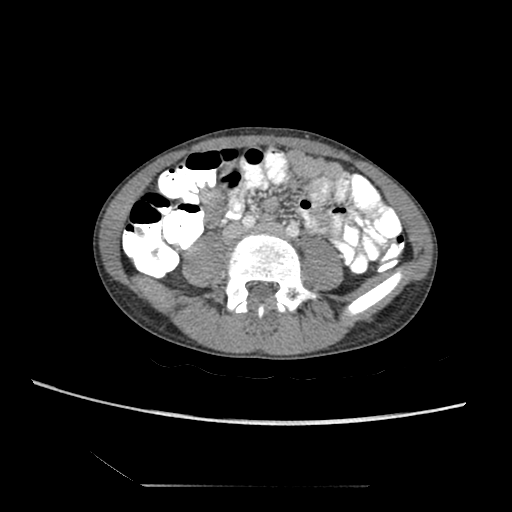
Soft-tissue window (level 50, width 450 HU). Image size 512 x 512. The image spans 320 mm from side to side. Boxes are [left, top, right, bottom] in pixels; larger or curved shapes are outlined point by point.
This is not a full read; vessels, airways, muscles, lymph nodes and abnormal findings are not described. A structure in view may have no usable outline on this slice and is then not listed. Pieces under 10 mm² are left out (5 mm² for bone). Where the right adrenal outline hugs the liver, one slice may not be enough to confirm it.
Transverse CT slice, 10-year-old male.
On this slice:
Small intestine: outline 264,145 302,150 338,162 360,174 392,209 401,230 381,244 377,257 363,272 355,273 346,266 344,255 329,240 304,230 304,223 295,210 301,187 294,181 252,191 240,217 229,218 217,228 208,229 201,190 212,189 216,185 221,167 235,161 247,149; outline 273,195 282,196 281,203 274,213 274,218 270,220 265,220 262,218 262,212 264,208 263,200 266,197. The large intestine is at outline 228,147 240,147 242,150 217,169 212,186 204,186 198,191 203,210 203,232 183,251 178,264 166,276 156,278 142,273 124,254 121,246 122,228 134,201 155,188 160,173 187,154; outline 402,233 405,237 405,245 399,261 393,267 379,271 377,269 377,264 384,245. Bones at outline 261,235 274,236 293,249 299,262 301,284 315,296 306,297 292,310 285,306 285,309 280,311 275,297 280,288 279,284 276,281 251,279 245,283 248,293 245,299 246,311 237,313 234,308 230,309 227,306 226,289 230,279 230,260 239,242 250,236; [258, 306, 263, 316]; outline 398,274 401,275 396,285 381,299 364,310 355,314 349,311 348,307 354,300 383,281 393,278. Skin surface at outline 244,126 292,128 335,140 389,174 420,205 436,238 435,272 421,306 395,333 365,347 304,359 225,357 195,351 150,333 126,315 112,299 98,273 93,251 96,220 111,193 134,170 158,154 210,132.